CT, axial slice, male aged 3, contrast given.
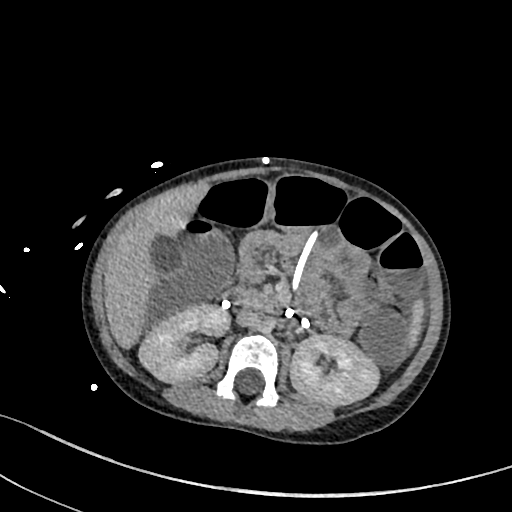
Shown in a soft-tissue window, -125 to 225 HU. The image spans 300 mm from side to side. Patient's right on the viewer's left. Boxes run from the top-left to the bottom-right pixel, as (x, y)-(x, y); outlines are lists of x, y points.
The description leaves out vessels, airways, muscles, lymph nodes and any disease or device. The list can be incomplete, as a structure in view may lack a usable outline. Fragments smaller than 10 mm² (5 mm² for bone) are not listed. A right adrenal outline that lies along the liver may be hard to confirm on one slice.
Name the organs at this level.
Vertebral canal, liver, gallbladder, spleen, duodenum, small bowel, large bowel, right kidney and left kidney.
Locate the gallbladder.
Outline (157, 232) (163, 232) (172, 236) (178, 243) (183, 255) (183, 268) (174, 275) (168, 277) (158, 275) (154, 271) (150, 264) (148, 256) (148, 241) (151, 236); area 4.5 cm².
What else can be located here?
- Vertebral canal: outline (248, 367) (257, 368) (263, 375) (263, 386) (261, 390) (252, 395) (238, 391) (235, 386) (235, 379) (238, 372)
- Liver: outline (204, 183) (208, 185) (205, 191) (177, 233) (157, 230) (147, 239) (146, 260) (156, 282) (135, 342) (130, 349) (123, 349) (112, 334) (104, 305) (103, 282) (108, 258) (125, 228) (143, 209) (171, 192); area 22.5 cm²
- Spleen: outline (417, 298) (421, 298) (424, 302) (424, 315) (419, 340) (415, 347) (410, 348) (408, 346) (410, 313) (412, 302); area 2.2 cm²
- Duodenum: outline (232, 287) (249, 288) (284, 304) (291, 304) (301, 308) (311, 317) (311, 328) (295, 337) (285, 338) (277, 332) (277, 320) (272, 316) (246, 310) (229, 311) (214, 300) (223, 291); area 7.9 cm²
- Small bowel: outline (257, 229) (337, 231) (344, 242) (367, 253) (377, 263) (379, 305) (361, 317) (357, 329) (348, 338) (317, 329) (311, 314) (292, 302) (292, 291) (286, 277) (270, 275) (259, 283) (241, 283) (236, 277) (238, 243) (245, 234); area 34.5 cm²
- Large bowel: outline (285, 173) (319, 176) (338, 184) (353, 196) (369, 196) (395, 214) (414, 236) (424, 258) (426, 278) (423, 290) (409, 305) (406, 334) (409, 354) (394, 371) (385, 372) (358, 339) (364, 316) (382, 303) (378, 259) (375, 254) (345, 241) (336, 227) (290, 231) (280, 229) (270, 219) (258, 227) (247, 229) (216, 224) (215, 227) (230, 241) (234, 250) (235, 265) (230, 284) (212, 299) (165, 315) (140, 337) (158, 282) (173, 278) (186, 268) (177, 237) (207, 189) (215, 183) (239, 177) (256, 176) (268, 180); area 69.9 cm²
- Right kidney: outline (207, 303) (218, 304) (230, 314) (229, 327) (225, 334) (218, 337) (190, 331) (186, 335) (186, 352) (190, 353) (200, 344) (210, 343) (218, 350) (216, 362) (207, 372) (186, 382) (171, 384) (160, 380) (140, 362) (138, 351) (141, 343) (164, 319) (182, 310); area 16.5 cm²
- Left kidney: outline (315, 334) (340, 336) (362, 351) (379, 371) (379, 382) (375, 389) (362, 399) (340, 407) (328, 407) (300, 393) (291, 380) (292, 356) (303, 340); area 17.1 cm²
- Bone: outline (249, 336) (262, 336) (267, 339) (275, 349) (277, 364) (273, 386) (277, 399) (273, 405) (260, 405) (258, 403) (264, 394) (265, 379) (262, 372) (253, 366) (240, 369) (235, 374) (231, 389) (232, 397) (224, 397) (218, 393) (218, 385) (228, 371) (234, 347) (240, 340)
- Body surface (skin): outline (255, 157) (287, 158) (326, 166) (376, 185) (417, 220) (443, 263) (451, 306) (449, 331) (430, 380) (414, 403) (396, 420) (353, 441) (338, 445) (281, 443) (244, 431) (193, 425) (164, 417) (136, 402) (108, 376) (88, 339) (81, 306) (86, 260) (100, 231) (122, 203) (186, 171) (217, 162)